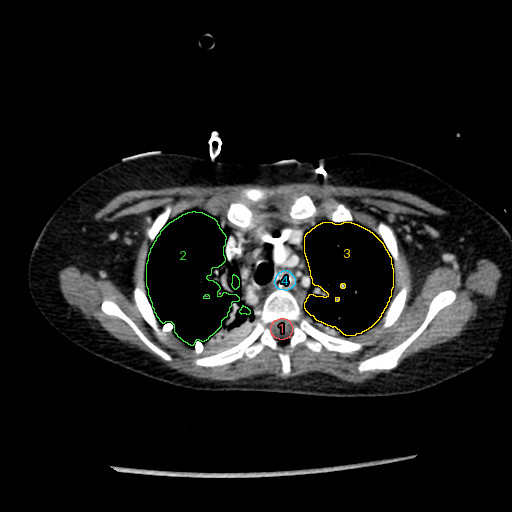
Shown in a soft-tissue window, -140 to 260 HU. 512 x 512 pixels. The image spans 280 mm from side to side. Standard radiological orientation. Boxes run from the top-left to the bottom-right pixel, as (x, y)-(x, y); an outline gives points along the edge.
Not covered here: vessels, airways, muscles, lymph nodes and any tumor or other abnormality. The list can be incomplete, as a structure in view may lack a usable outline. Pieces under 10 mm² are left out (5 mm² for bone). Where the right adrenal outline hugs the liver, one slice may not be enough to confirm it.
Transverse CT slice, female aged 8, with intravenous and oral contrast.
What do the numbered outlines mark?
1: spinal canal
2: right lung
3: left lung
4: esophagus
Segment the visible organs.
The spinal canal is at outline (280, 318) (289, 320) (292, 325) (292, 332) (290, 336) (284, 339) (276, 338) (270, 332) (270, 326) (272, 322). Right lung at outline (192, 211) (214, 218) (225, 234) (225, 261) (213, 267) (206, 277) (219, 285) (218, 296) (226, 292) (236, 294) (239, 300) (231, 303) (221, 326) (208, 339) (197, 339) (190, 345) (177, 336) (170, 321) (162, 323) (156, 316) (146, 286) (146, 263) (160, 231) (169, 222); (231, 274)-(239, 289); (239, 305)-(250, 314); 25.5 cm². Left lung: outline (322, 222) (351, 222) (369, 230) (383, 243) (391, 257) (393, 287) (389, 301) (379, 319) (355, 335) (345, 335) (334, 326) (316, 320) (304, 308) (309, 294) (328, 295) (312, 283) (304, 253) (305, 234); 24.0 cm². The esophagus is at outline (283, 270) (289, 271) (295, 278) (295, 284) (287, 290) (279, 289) (274, 284) (276, 275); 1.1 cm². Bones at outline (105, 301) (113, 302) (132, 321) (142, 334) (153, 345) (165, 353) (169, 357) (169, 359) (165, 359) (149, 347) (124, 319) (118, 316) (107, 314) (103, 311) (101, 306); outline (138, 288) (145, 295) (151, 308) (155, 329) (143, 317) (137, 306) (135, 300) (135, 292); (148, 209)-(169, 238); outline (258, 323) (262, 325) (264, 329) (267, 329) (269, 331) (270, 335) (275, 342) (274, 347) (265, 344) (261, 340) (262, 334) (260, 333) (248, 346) (251, 347) (259, 345) (261, 347) (259, 352) (252, 357) (248, 356) (244, 352) (240, 357) (221, 365) (206, 366) (201, 365) (197, 362) (198, 360) (205, 357) (213, 356) (236, 346) (254, 330); outline (232, 204) (242, 204) (249, 210) (251, 213) (251, 217) (248, 225) (239, 225) (230, 218) (228, 218) (228, 212); (246, 190)-(262, 200); outline (278, 290) (284, 290) (293, 297) (296, 301) (299, 313) (295, 319) (287, 319) (284, 317) (280, 317) (276, 320) (265, 322) (262, 319) (261, 313) (264, 309) (266, 300) (271, 294); (280, 355)-(289, 373); outline (303, 196) (307, 196) (311, 200) (315, 210) (310, 216) (306, 218) (294, 218) (290, 214) (292, 206) (297, 199); outline (303, 320) (306, 321) (313, 328) (324, 334) (355, 343) (358, 345) (358, 347) (349, 352) (341, 352) (336, 350) (330, 350) (323, 344) (320, 347) (319, 351) (315, 351) (311, 349) (308, 344) (316, 343) (318, 340) (305, 331) (303, 332) (305, 338) (292, 345) (291, 339) (294, 334) (294, 330) (296, 328) (301, 328); (332, 205)-(351, 221); outline (448, 290) (455, 294) (454, 300) (438, 311) (428, 322) (421, 333) (404, 349) (393, 367) (381, 369) (374, 368) (361, 371) (359, 369) (360, 365) (366, 360) (384, 354) (396, 348) (409, 338) (425, 321) (430, 304) (433, 299) (443, 291); (378, 225)-(397, 258); outline (403, 289) (405, 289) (404, 305) (396, 320) (391, 325) (387, 326) (385, 324) (390, 307) (395, 297). Skin surface: outline (146, 152) (208, 157) (231, 163) (318, 161) (340, 154) (368, 152) (398, 158) (430, 171) (510, 230) (510, 299) (491, 352) (475, 367) (422, 391) (382, 397) (326, 397) (189, 389) (146, 377) (86, 351) (58, 332) (35, 304) (28, 282) (32, 250) (47, 221) (79, 186) (117, 162).